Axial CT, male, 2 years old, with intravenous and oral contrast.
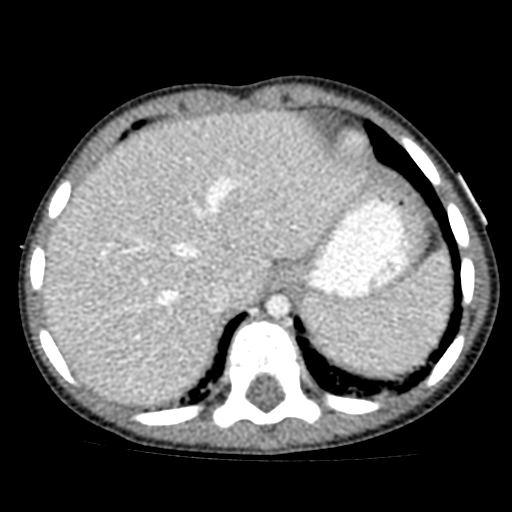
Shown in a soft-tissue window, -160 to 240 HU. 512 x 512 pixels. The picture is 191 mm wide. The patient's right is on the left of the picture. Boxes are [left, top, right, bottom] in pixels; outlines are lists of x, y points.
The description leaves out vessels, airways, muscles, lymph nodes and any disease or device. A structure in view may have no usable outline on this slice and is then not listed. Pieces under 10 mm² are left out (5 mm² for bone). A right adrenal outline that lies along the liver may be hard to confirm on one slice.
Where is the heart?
Outline 324,113 338,114 359,126 364,131 369,142 369,151 367,154 358,159 349,158 343,155 335,147 318,122 318,117.
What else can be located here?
Liver: outline 236,110 293,112 312,125 340,156 369,163 373,176 347,202 303,257 273,261 261,293 220,315 209,353 197,377 185,391 170,401 149,406 130,406 106,399 88,388 74,373 54,339 44,312 44,269 56,223 84,178 124,141 164,122
Spinal canal: outline 261,372 275,374 279,378 283,388 283,398 281,402 270,409 262,409 255,406 249,400 247,395 247,388 250,381 256,374
Esophagus: outline 281,261 291,262 297,268 296,284 293,289 288,292 280,292 271,289 268,286 267,282 268,274 271,267
Stomach: outline 375,180 384,180 405,189 425,218 429,236 413,267 389,287 361,299 331,298 298,289 299,263 349,203
Spleen: outline 442,243 447,249 452,276 449,314 437,343 417,367 397,377 373,377 337,365 319,349 302,321 298,308 301,296 346,302 372,298 401,282
Left lung: outline 368,123 379,128 402,148 429,182 447,218 457,256 456,268 450,246 431,207 422,193 400,171 378,158 366,128; [441, 313, 457, 349]
Bones: [30, 247, 44, 288]; outline 42,330 46,331 50,335 57,347 67,366 69,374 73,379 72,383 68,381 56,369 47,356 41,345 40,340 40,333; [49, 182, 70, 217]; outline 191,406 197,407 196,414 189,419 175,424 149,425 141,422 136,418 136,416 140,414; outline 261,321 276,324 291,340 295,361 299,366 301,392 319,409 319,415 313,422 287,416 276,422 257,424 243,418 221,427 214,421 214,412 226,402 232,390 228,372 235,337 244,326 with a hole 259,372 274,374 286,394 285,399 266,414 244,397 249,382; [327, 395, 378, 414]; outline 404,138 413,142 428,157 436,169 439,177 439,182 437,184 431,181 411,156 402,140; [428, 336, 463, 385]; [448, 204, 468, 246]; [461, 258, 474, 302]
Skin surface: outline 292,75 336,80 377,97 410,123 469,188 485,220 499,280 495,319 477,361 445,400 414,421 373,439 319,451 271,456 180,452 134,443 92,424 65,405 45,381 30,353 21,324 18,302 21,251 34,213 50,182 76,144 98,121 142,94 180,84 240,84